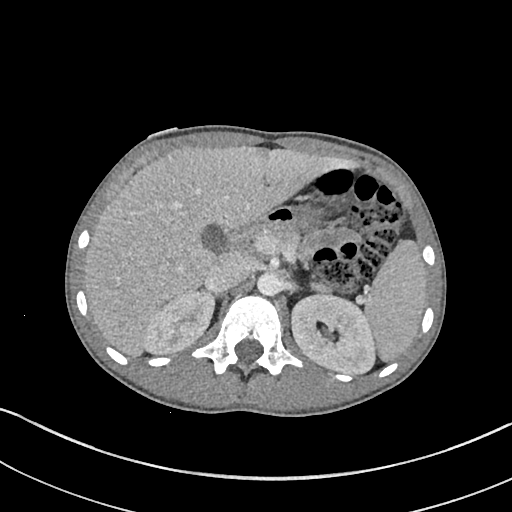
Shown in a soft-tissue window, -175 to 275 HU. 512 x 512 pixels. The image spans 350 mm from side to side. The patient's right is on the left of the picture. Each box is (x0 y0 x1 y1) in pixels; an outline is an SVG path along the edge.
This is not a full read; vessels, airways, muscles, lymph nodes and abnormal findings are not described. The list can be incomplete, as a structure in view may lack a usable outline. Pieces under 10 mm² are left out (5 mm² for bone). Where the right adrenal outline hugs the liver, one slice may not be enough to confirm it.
Axial CT, boy aged 16, contrast given.
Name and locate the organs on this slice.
[{"structure": "spinal canal", "location": ["(236 338 262 361)"]},
{"structure": "liver", "location": ["outline M181 147L283 149L348 159L356 165L323 171L231 233L218 219L206 221L199 228L197 237L200 247L213 261L202 283L171 297L152 312L144 327L142 351L133 356L112 345L94 321L85 291L86 250L102 212L127 181L155 159Z"]},
{"structure": "gallbladder", "location": ["(200 221 228 257)"]},
{"structure": "spleen", "location": ["outline M404 240H412L420 252L425 277L423 312L412 342L396 358L385 361L378 354L365 306L377 273L392 251Z"]},
{"structure": "stomach", "location": ["(292 202 332 229)"]},
{"structure": "pancreas", "location": ["(254 230 300 263)"]},
{"structure": "duodenum", "location": ["outline M285 205L291 208L297 221L298 227L278 228L262 233L254 241L253 249L251 251L242 252L232 248L231 244L233 238L243 228L271 210Z"]},
{"structure": "small intestine", "location": ["outline M327 225H335L341 228L353 230L360 236V239L343 241L337 247H334L329 244L320 245L311 252L309 262L307 264L302 263L299 259V253L304 235L307 232Z"]},
{"structure": "large intestine", "location": ["outline M339 168L368 172L385 182L401 201L406 214L391 251L371 278L351 296L342 295L311 276L312 254L318 248L329 246L337 250L345 242L362 239L356 230L333 222L335 210L310 186L320 174Z"]},
{"structure": "right kidney", "location": ["outline M191 291L208 292L214 298L213 313L203 333L193 342L174 353L155 355L146 351L144 349L145 333L153 314L168 301Z"]},
{"structure": "left kidney", "location": ["outline M315 294L342 297L355 304L363 313L373 337L376 354L372 367L365 373L352 375L322 367L309 359L296 344L291 327L292 309L299 300Z"]},
{"structure": "skeleton", "location": ["(76 291 86 315)", "(78 230 89 248)", "(106 347 127 364)", "(149 357 169 366)", "outline M247 296L262 298L275 308L280 323L281 344L301 362L300 367L286 363L279 373L272 374L256 361L264 352V347L259 340L252 342L240 340L234 346L237 357L235 363L228 364L222 373L216 372L214 361L210 357L192 355L198 348L206 346L217 337L231 305Z", "(336 374 351 381)", "(379 363 397 377)", "(422 246 434 264)", "(422 308 433 332)"]},
{"structure": "outer skin contour", "location": ["outline M206 125L239 126L267 133L317 132L338 136L381 152L410 178L427 207L441 246L445 266V307L433 345L402 381L361 403L317 415L285 417L251 411L203 413L170 407L134 391L103 369L90 355L74 328L65 293L68 247L83 209L109 171L141 141L162 130Z"]}]